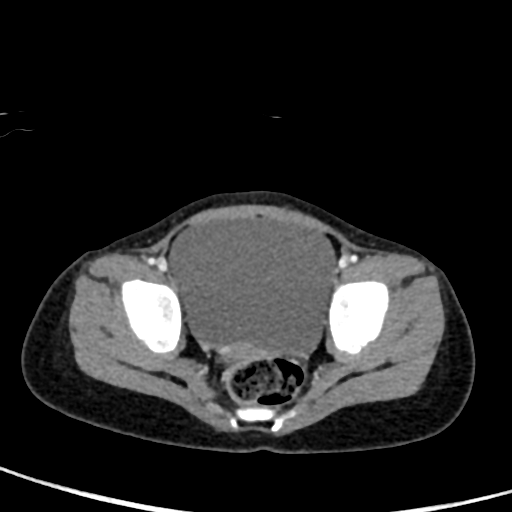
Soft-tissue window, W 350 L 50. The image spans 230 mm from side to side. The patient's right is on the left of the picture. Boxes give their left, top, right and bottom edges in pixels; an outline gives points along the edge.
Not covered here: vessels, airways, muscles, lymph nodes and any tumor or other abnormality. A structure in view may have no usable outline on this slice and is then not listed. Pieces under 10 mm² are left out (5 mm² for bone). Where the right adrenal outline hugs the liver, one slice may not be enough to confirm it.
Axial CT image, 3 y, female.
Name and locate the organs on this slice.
| Structure | Location |
|---|---|
| Urinary bladder | outline (232, 216) (274, 218) (302, 224) (319, 231) (329, 241) (334, 253) (331, 284) (321, 334) (308, 353) (268, 353) (247, 341) (208, 347) (195, 339) (170, 266) (170, 249) (177, 236) (191, 224); 38.0 cm² |
| Rectum | outline (263, 355) (286, 356) (299, 361) (306, 371) (305, 383) (298, 396) (284, 405) (240, 406) (228, 395) (225, 385) (226, 373) (232, 365) (240, 361); 7.2 cm² |
| Uterus and cervix | outline (234, 343) (249, 344) (253, 346) (258, 353) (254, 356) (244, 359) (226, 359) (223, 357) (221, 351) (224, 347); 1.0 cm² |
| Bones | outline (133, 280) (165, 286) (175, 295) (179, 305) (179, 336) (172, 349) (168, 351) (151, 349) (132, 328) (124, 305) (122, 289) (125, 283); left=239, top=410, right=271, bottom=419; left=274, top=420, right=280, bottom=429; outline (357, 282) (382, 284) (387, 291) (387, 307) (376, 336) (358, 351) (352, 353) (340, 349) (336, 345) (330, 327) (330, 309) (336, 292) (342, 286) |
| Skin surface | outline (256, 190) (280, 191) (299, 197) (364, 230) (415, 250) (445, 275) (467, 319) (475, 356) (468, 398) (448, 426) (414, 443) (369, 451) (307, 455) (226, 453) (165, 445) (101, 429) (55, 411) (32, 392) (24, 378) (21, 363) (26, 332) (45, 293) (71, 263) (198, 199) (225, 192) |